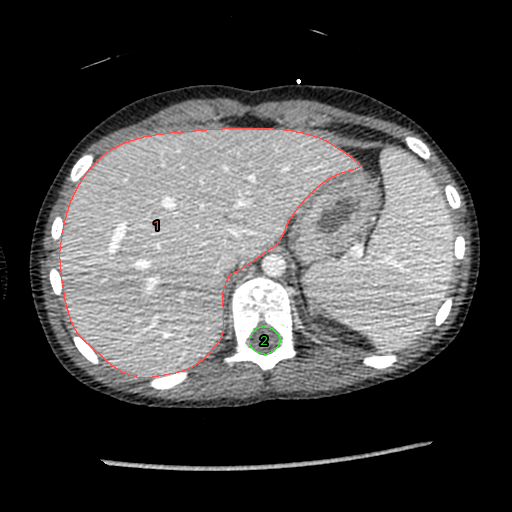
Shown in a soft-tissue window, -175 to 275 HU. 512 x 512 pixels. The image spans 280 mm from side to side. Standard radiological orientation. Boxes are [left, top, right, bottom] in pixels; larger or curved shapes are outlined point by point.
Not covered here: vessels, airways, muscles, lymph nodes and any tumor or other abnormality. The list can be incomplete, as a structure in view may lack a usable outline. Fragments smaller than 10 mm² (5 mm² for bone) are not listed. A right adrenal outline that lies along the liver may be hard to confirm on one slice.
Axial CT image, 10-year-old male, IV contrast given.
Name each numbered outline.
1: liver
2: spinal canal
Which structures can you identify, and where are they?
Spinal canal: [249, 326, 280, 354]
Liver: outline 222,128 273,128 310,134 342,150 360,166 332,176 318,186 289,219 277,244 228,277 222,292 223,331 217,344 202,360 175,373 152,377 129,375 112,366 86,343 70,321 59,259 61,233 70,200 88,169 119,144 155,134
Spleen: outline 392,144 410,152 433,175 449,209 454,261 447,295 424,336 404,351 383,354 361,334 318,313 304,292 302,277 305,268 314,262 357,258 364,253 384,204 379,153 384,146
Stomach: outline 355,171 365,172 379,187 380,204 373,225 362,238 339,253 307,262 299,261 287,241 288,229 295,214 324,183
Bones: [49, 269, 61, 294]; [51, 217, 62, 238]; [71, 155, 92, 180]; [74, 337, 97, 363]; [151, 372, 184, 389]; outline 255,278 276,281 290,293 287,297 291,315 290,343 295,354 290,358 281,359 268,369 263,369 250,360 228,361 227,359 240,351 232,316 233,295 239,286 with a hole 262,321 272,325 283,338 281,346 266,356 258,354 244,343 252,329; [364, 355, 395, 368]; [406, 137, 430, 158]; [436, 299, 451, 325]; [445, 186, 460, 208]; [454, 236, 465, 259]
Skin surface: [1, 256, 3, 275]; outline 208,84 245,89 311,84 354,90 403,113 436,142 469,190 479,232 479,268 471,303 458,333 440,353 407,375 358,391 321,399 271,400 218,409 162,409 134,405 92,389 65,369 52,351 40,324 29,278 34,227 50,185 74,147 114,112 152,94